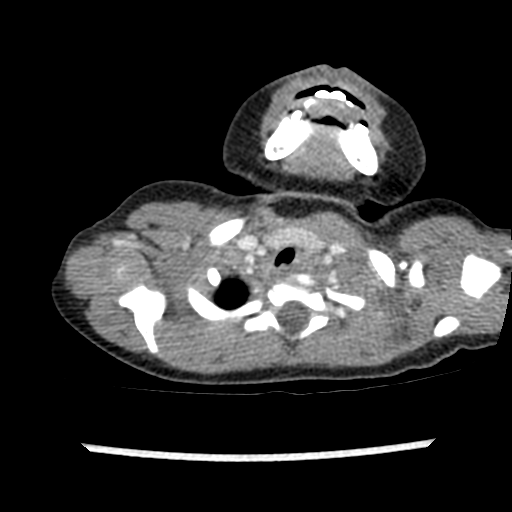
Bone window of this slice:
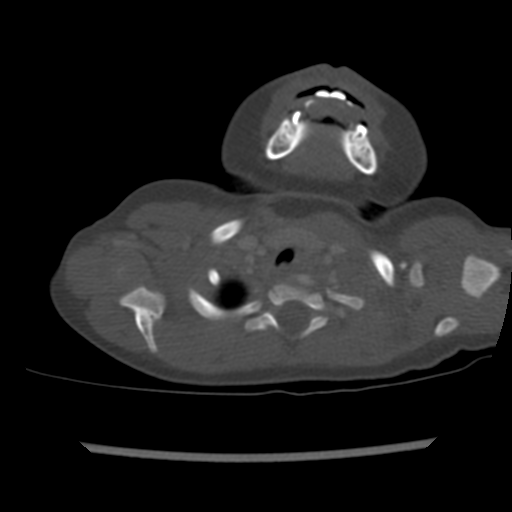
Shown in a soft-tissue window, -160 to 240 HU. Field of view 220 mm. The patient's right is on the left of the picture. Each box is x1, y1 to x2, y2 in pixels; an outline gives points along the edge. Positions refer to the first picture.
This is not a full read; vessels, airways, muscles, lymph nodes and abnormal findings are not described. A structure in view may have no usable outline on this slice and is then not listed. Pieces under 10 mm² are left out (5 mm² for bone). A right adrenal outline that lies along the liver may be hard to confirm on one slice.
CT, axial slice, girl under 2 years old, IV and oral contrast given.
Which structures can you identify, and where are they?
Right lung: outline [227, 280, 237, 280, 241, 282, 245, 287, 247, 293, 243, 302, 232, 309, 226, 309, 220, 306, 216, 301, 216, 296, 220, 286]
Esophagus: x1=266 y1=264 x2=293 y2=281
Spinal canal: outline [290, 302, 297, 302, 303, 305, 308, 312, 308, 320, 305, 326, 296, 331, 285, 330, 281, 327, 279, 323, 280, 310, 284, 305]
Bones: outline [140, 285, 143, 285, 150, 291, 159, 292, 164, 299, 163, 312, 161, 316, 153, 322, 152, 327, 154, 341, 157, 346, 157, 350, 154, 352, 150, 350, 143, 335, 137, 328, 134, 319, 134, 312, 130, 308, 122, 306, 119, 303, 119, 299, 122, 296]; outline [190, 289, 193, 289, 201, 294, 215, 306, 225, 312, 226, 315, 216, 320, 211, 320, 200, 315, 192, 306, 189, 300, 188, 295]; x1=207 y1=268 x2=220 y2=285; x1=211 y1=219 x2=241 y2=244; x1=233 y1=300 x2=261 y2=315; x1=244 y1=311 x2=278 y2=330; outline [296, 112, 300, 112, 299, 121, 305, 125, 305, 130, 301, 140, 286, 155, 276, 159, 269, 158, 266, 154, 266, 148, 270, 139, 280, 127, 282, 122, 284, 120, 291, 121, 292, 116]; outline [276, 284, 286, 284, 303, 290, 309, 294, 319, 293, 324, 303, 324, 306, 320, 310, 315, 310, 300, 300, 296, 299, 289, 299, 280, 306, 275, 306, 268, 297, 268, 292]; x1=298 y1=275 x2=309 y2=283; x1=302 y1=315 x2=327 y2=336; x1=326 y1=289 x2=363 y2=310; outline [358, 125, 361, 125, 366, 128, 366, 136, 375, 155, 375, 169, 372, 173, 365, 173, 358, 169, 349, 160, 344, 150, 344, 134, 349, 130, 354, 130]; outline [373, 251, 384, 254, 391, 260, 394, 266, 394, 278, 392, 285, 388, 285, 373, 269, 371, 262, 371, 253]; x1=409 y1=261 x2=423 y2=287; x1=434 y1=316 x2=458 y2=336; outline [469, 256, 474, 256, 486, 260, 495, 265, 499, 271, 497, 279, 478, 298, 467, 294, 460, 283, 462, 278, 464, 261, 466, 257]
Skin surface: outline [320, 66, 352, 72, 390, 96, 411, 117, 423, 144, 425, 165, 416, 187, 403, 200, 393, 204, 368, 201, 358, 210, 365, 221, 373, 221, 409, 202, 434, 196, 460, 204, 489, 224, 510, 230, 511, 272, 507, 303, 510, 308, 492, 341, 430, 367, 381, 379, 204, 387, 174, 383, 139, 371, 81, 335, 62, 316, 52, 293, 54, 277, 74, 238, 137, 190, 164, 180, 216, 184, 232, 195, 262, 194, 262, 188, 228, 173, 224, 161, 224, 140, 230, 123, 244, 102, 266, 84]